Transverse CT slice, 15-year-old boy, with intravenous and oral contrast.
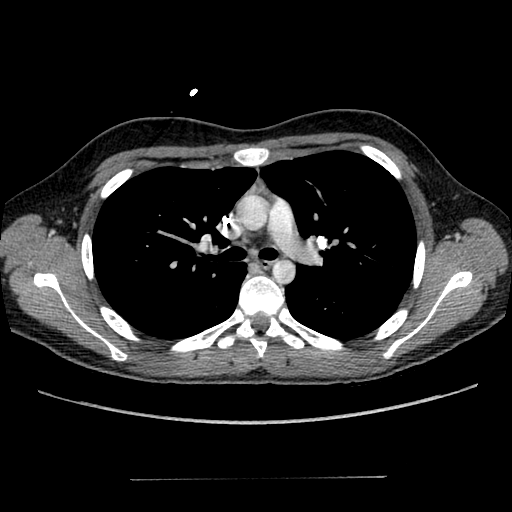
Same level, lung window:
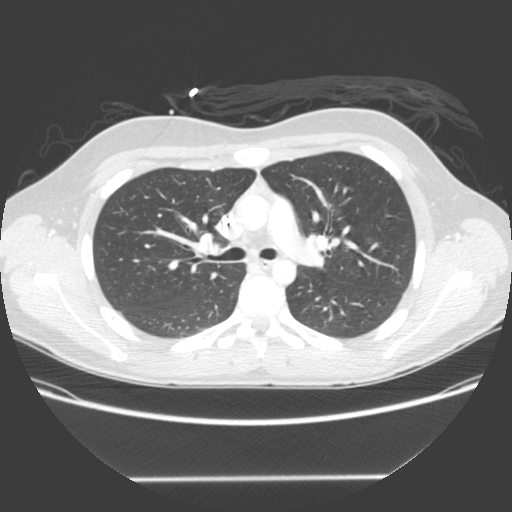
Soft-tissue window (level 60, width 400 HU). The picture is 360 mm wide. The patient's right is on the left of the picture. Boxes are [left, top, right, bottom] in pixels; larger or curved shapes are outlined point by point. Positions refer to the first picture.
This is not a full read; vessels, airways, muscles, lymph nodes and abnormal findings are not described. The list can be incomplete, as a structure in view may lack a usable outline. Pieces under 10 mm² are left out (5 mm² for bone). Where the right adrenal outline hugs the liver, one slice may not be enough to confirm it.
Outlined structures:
| Structure | Location |
|---|---|
| Right lung | outline 167,167 211,171 250,168 256,174 253,182 214,226 227,240 225,246 213,241 207,232 196,241 159,228 153,232 186,244 199,258 209,254 217,256 234,247 245,253 239,260 245,265 245,275 231,314 185,337 151,335 134,326 116,310 100,288 92,251 96,220 109,196 136,176 with a hole 183,216 196,224 195,231 181,220 with a hole 173,259 178,260 178,265 171,270 168,265 |
| Spinal canal | [250, 313, 270, 331] |
| Esophagus | [259, 260, 272, 271] |
| Left lung | outline 334,151 359,154 386,170 403,192 415,228 411,278 397,305 375,328 347,338 333,337 301,323 290,312 286,300 286,287 296,277 297,266 320,268 324,264 323,253 335,247 340,239 315,233 305,236 300,232 292,205 280,194 280,163 with a hole 305,179 320,189 326,200 326,206 321,202 313,187 304,181 with a hole 314,211 320,216 316,222 311,217 with a hole 346,240 358,247 355,250 349,248 344,243 |
| Bones | outline 37,273 53,274 58,281 58,285 62,295 73,312 89,328 125,354 125,359 114,359 112,357 109,347 104,341 88,331 76,320 65,306 61,296 52,287 37,286 33,282 33,278; [81, 235, 92, 278]; outline 124,170 131,171 129,177 108,195 103,196 101,194 101,191 107,182 116,174; outline 103,307 110,309 116,313 128,325 131,333 137,339 129,339 115,331 104,319 101,313 101,309; outline 236,310 239,310 243,314 245,321 249,321 250,327 253,330 253,334 251,336 244,337 236,331 243,323 240,321 234,323 222,331 208,347 187,351 179,351 174,349 174,346 178,342 225,322 232,316; [218, 336, 233, 348]; [234, 148, 267, 165]; [239, 276, 283, 315]; [251, 338, 266, 356]; outline 272,318 283,329 285,332 284,335 277,334 271,336 266,333 270,326; outline 283,308 285,308 288,311 289,315 296,322 324,336 336,340 340,345 339,348 330,350 314,346 279,318 279,314; [284, 335, 303, 348]; outline 363,146 375,148 385,154 399,170 399,176 395,176 377,161 368,156 363,151; outline 402,310 406,312 406,316 402,324 389,335 381,339 376,339 381,326 394,314; outline 460,271 468,271 471,273 472,277 470,282 464,287 454,288 450,290 441,299 430,318 414,334 404,340 390,356 385,357 384,354 395,341 408,335 426,319 450,278; [414, 243, 425, 287] |
| Skin surface | outline 336,108 370,110 397,121 411,131 453,177 508,217 510,296 499,320 486,331 431,362 370,383 336,383 321,387 189,387 137,383 82,369 22,337 12,328 1,295 2,213 15,195 53,172 94,137 122,122 152,116 180,116 247,129 |